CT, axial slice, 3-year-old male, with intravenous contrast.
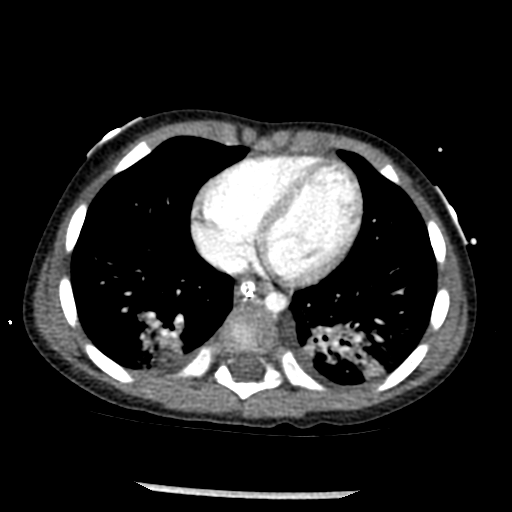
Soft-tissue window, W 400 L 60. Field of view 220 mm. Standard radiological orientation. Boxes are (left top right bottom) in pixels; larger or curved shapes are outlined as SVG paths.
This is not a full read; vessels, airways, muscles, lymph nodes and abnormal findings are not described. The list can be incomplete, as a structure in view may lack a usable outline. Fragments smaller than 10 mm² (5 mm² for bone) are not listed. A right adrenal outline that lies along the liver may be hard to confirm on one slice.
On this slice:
[{"structure": "vertebral canal", "location": ["outline M242 352H251L258 357L261 363V368L259 374L256 377L251 379H244L237 376L234 373V359Z"]},
{"structure": "right lung", "location": ["outline M180 136L201 138L223 146H242L247 150L240 159L208 177L195 192L189 208V238L193 249L214 270L231 279V308L215 330L195 347L183 336L186 319L182 312L166 321L153 309H141L135 314L141 325L135 339L121 342L105 353L88 335L78 313L72 284L74 249L88 209L99 192L115 176L161 144Z"]},
{"structure": "left lung", "location": ["outline M342 150L360 156L402 190L425 226L435 262V295L427 323L418 334H412L404 326L393 330L378 316L357 314L330 324L308 325L303 335L298 331V312L291 305L294 295L317 285L344 263L362 228V188L356 172L339 155Z"]},
{"structure": "heart", "location": ["outline M290 153L334 158L354 175L361 195V213L355 236L346 252L326 274L303 285L283 284L256 274L229 273L211 264L198 251L192 234V208L200 190L212 178L239 162L258 156Z"]},
{"structure": "esophagus", "location": ["outline M246 276H255L261 283L260 293L250 301H242L236 296V285L241 279Z"]},
{"structure": "bone", "location": ["(59 279 76 325)", "(66 205 85 250)", "outline M87 345L93 346L106 357L121 367L131 378V380L123 382L105 372L89 356L86 351Z", "(115 142 149 171)", "(181 349 209 375)", "outline M221 366L226 367L232 380L236 383L263 382L269 367L279 374L277 378L280 381L274 387L261 389L250 394L245 398H242L236 392L217 380L215 373Z", "outline M288 352L291 354L301 370L318 384L322 388L321 389H311L291 382L286 374L282 361L283 356Z", "outline M421 345H425L427 349L419 363L403 379L396 384L385 389H379V387L386 381L388 377Z", "(381 165 397 181)", "(428 221 445 262)", "(431 290 449 328)"]},
{"structure": "body surface (skin)", "location": ["outline M190 109L219 111L263 121L350 124L394 146L437 187L453 209L466 236L476 292V317L471 340L459 363L440 384L413 403L362 424L253 428L175 420L118 407L73 383L41 355L24 324V289L40 238L64 190L92 148L114 129L141 117Z"]}]